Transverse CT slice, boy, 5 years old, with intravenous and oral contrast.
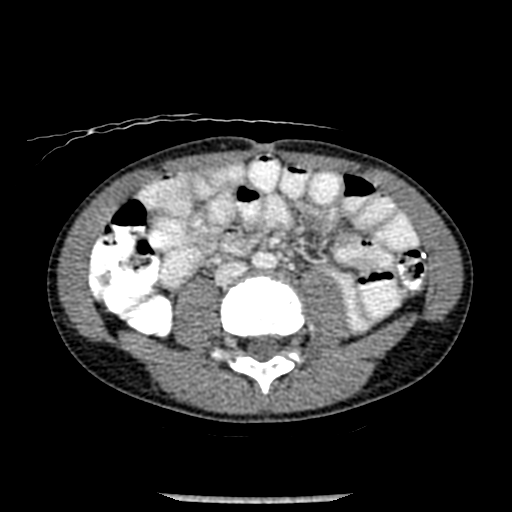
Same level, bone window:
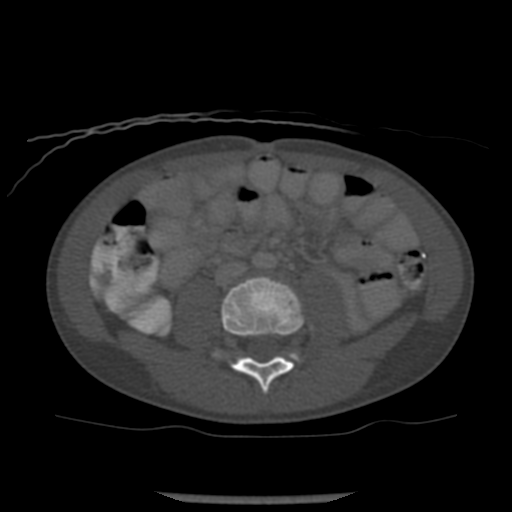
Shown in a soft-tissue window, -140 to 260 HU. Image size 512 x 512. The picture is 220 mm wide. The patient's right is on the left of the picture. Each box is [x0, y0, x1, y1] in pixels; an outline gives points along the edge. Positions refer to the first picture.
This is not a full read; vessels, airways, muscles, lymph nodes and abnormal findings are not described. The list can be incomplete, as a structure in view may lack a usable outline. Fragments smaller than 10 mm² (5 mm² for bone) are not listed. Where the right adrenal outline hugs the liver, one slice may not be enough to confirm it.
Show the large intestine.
Outline 132,197 139,199 147,208 149,241 160,256 157,285 173,308 169,333 163,338 141,333 104,308 92,297 89,287 88,264 94,242 112,213; outline 413,246 422,248 424,250 428,273 427,282 423,291 417,295 409,296 405,293 401,285 397,272 396,258 402,250; 16.6 cm².
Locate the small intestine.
Outline 262,151 275,152 286,160 305,166 361,174 383,190 404,212 420,245 406,246 395,255 395,274 405,299 391,315 378,320 366,331 353,333 348,326 338,280 314,264 322,249 321,238 301,225 268,233 246,257 218,250 175,291 162,284 162,255 151,240 150,212 136,193 138,189 168,172 228,164; 48.4 cm².
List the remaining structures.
Bones: outline 263,277 280,281 293,291 300,302 299,313 303,318 303,324 296,331 286,335 268,332 243,336 224,329 221,321 221,304 230,289 249,279; outline 277,355 282,356 293,362 294,366 289,371 275,377 269,384 268,390 265,393 262,391 256,379 245,373 236,371 230,365 231,363 235,363 239,357 248,356 258,362 266,362
Skin surface: outline 218,135 259,140 307,138 343,146 398,168 441,205 467,246 472,266 472,290 460,332 432,370 391,395 340,413 288,423 233,424 185,415 134,398 107,385 78,362 56,328 47,295 49,259 64,223 95,187 124,166 175,144